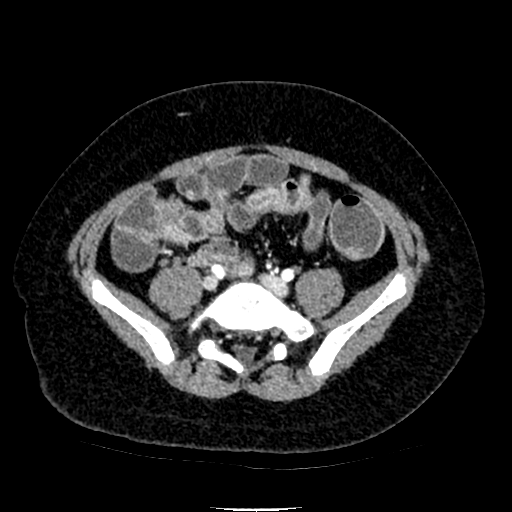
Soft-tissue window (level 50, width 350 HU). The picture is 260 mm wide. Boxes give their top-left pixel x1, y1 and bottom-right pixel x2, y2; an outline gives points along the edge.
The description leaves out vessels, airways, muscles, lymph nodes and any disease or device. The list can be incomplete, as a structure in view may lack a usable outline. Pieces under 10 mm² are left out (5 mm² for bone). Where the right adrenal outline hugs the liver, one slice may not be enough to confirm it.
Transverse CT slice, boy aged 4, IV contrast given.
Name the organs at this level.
Small intestine and large intestine.
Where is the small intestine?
Outline [254, 153, 274, 156, 288, 165, 285, 177, 273, 185, 254, 187, 243, 181, 232, 193, 224, 212, 224, 232, 233, 247, 251, 252, 255, 260, 254, 272, 228, 279, 220, 264, 206, 267, 189, 265, 189, 257, 208, 240, 190, 242, 184, 247, 163, 240, 160, 237, 162, 208, 158, 198, 167, 198, 173, 192, 185, 204, 206, 210, 210, 206, 208, 200, 188, 200, 176, 190, 176, 180, 187, 173, 203, 172, 212, 164, 232, 156]; outline [301, 172, 307, 172, 310, 175, 309, 190, 313, 196, 320, 188, 325, 188, 330, 196, 330, 208, 324, 219, 322, 239, 319, 246, 314, 251, 308, 251, 303, 246, 301, 240, 309, 217, 309, 214, 306, 211, 300, 210, 304, 198, 302, 186, 298, 180, 298, 175].
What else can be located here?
- Large intestine: outline [147, 187, 155, 189, 155, 202, 161, 211, 157, 253, 153, 264, 147, 269, 127, 272, 119, 268, 112, 259, 110, 247, 112, 225, 120, 210]; outline [287, 178, 292, 178, 296, 181, 302, 192, 301, 204, 296, 212, 291, 214, 273, 211, 266, 212, 259, 217, 252, 228, 246, 231, 238, 231, 231, 226, 226, 214, 231, 205, 243, 201, 254, 190, 276, 186]; outline [344, 194, 354, 194, 364, 198, 375, 208, 381, 218, 384, 227, 383, 240, 379, 249, 370, 257, 352, 260, 339, 251, 330, 239, 329, 221, 332, 208, 336, 200]
- Bones: outline [94, 280, 99, 280, 124, 306, 147, 320, 161, 331, 168, 341, 174, 356, 168, 364, 163, 363, 156, 357, 145, 338, 126, 319, 93, 298, 91, 288]; outline [240, 283, 252, 283, 270, 292, 287, 308, 307, 320, 313, 332, 304, 339, 295, 341, 277, 326, 260, 330, 232, 329, 221, 325, 209, 316, 204, 316, 195, 327, 192, 326, 220, 295]; outline [205, 340, 211, 340, 214, 343, 214, 347, 219, 352, 222, 354, 229, 355, 236, 360, 243, 369, 240, 372, 238, 372, 216, 359, 204, 357, 200, 353, 198, 348, 200, 344]; x1=273 y1=343 x2=286 y2=359; outline [397, 274, 401, 274, 405, 279, 405, 293, 363, 323, 344, 342, 333, 359, 329, 369, 320, 375, 314, 375, 309, 363, 327, 335, 338, 326, 347, 323, 366, 310, 380, 296]
- Skin surface: outline [235, 80, 286, 81, 318, 86, 351, 98, 383, 117, 414, 146, 443, 183, 458, 207, 477, 251, 485, 309, 479, 330, 466, 352, 443, 383, 414, 412, 385, 432, 349, 447, 314, 454, 273, 455, 143, 445, 91, 431, 65, 418, 48, 402, 38, 381, 26, 337, 22, 306, 14, 288, 13, 266, 22, 236, 42, 199, 79, 153, 127, 111, 168, 92]